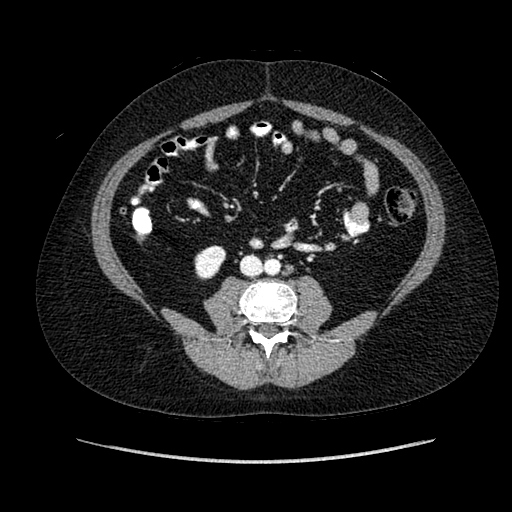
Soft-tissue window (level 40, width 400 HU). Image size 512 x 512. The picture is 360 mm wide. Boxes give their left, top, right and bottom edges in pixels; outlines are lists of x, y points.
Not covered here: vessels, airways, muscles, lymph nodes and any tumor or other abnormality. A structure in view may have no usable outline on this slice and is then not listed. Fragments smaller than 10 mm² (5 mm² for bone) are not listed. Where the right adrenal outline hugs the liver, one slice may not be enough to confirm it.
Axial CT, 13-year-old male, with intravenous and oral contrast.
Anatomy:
The small intestine is at outline (214, 132) (219, 132) (222, 136) (214, 148) (219, 163) (217, 174) (211, 176) (203, 170) (202, 160) (206, 148) (202, 144) (170, 157) (167, 160) (168, 163) (164, 171) (164, 181) (156, 187) (149, 188) (139, 204) (148, 209) (150, 222) (150, 237) (147, 241) (141, 243) (134, 229) (134, 207) (128, 202) (128, 198) (133, 194) (149, 164) (160, 158) (160, 142) (177, 136) (190, 138); outline (193, 197) (199, 198) (204, 202) (208, 214) (190, 211) (186, 207) (188, 200); left=226, top=126, right=240, bottom=139; left=247, top=235, right=263, bottom=248; outline (258, 120) (266, 120) (273, 128) (283, 132) (292, 144) (291, 152) (285, 153) (279, 146) (272, 145) (270, 135) (266, 132) (256, 136) (251, 135) (248, 126) (251, 123); outline (295, 121) (322, 131) (330, 128) (343, 137) (355, 141) (356, 149) (366, 154) (378, 171) (378, 184) (371, 192) (370, 198) (369, 228) (352, 242) (328, 253) (309, 252) (292, 245) (273, 248) (270, 243) (275, 237) (286, 233) (282, 224) (293, 213) (299, 221) (297, 238) (300, 241) (323, 245) (337, 239) (339, 232) (346, 229) (341, 216) (347, 201) (352, 198) (354, 204) (368, 187) (368, 181) (364, 169) (344, 151) (339, 150) (336, 153) (337, 164) (333, 165) (327, 156) (327, 149) (332, 146) (325, 139) (314, 143) (297, 135) (292, 127). The large intestine is at left=118, top=206, right=128, bottom=215; outline (391, 185) (416, 190) (419, 193) (420, 209) (418, 215) (413, 220) (407, 223) (395, 225) (388, 218) (384, 208) (383, 194) (386, 188). Right kidney at outline (215, 245) (221, 246) (224, 249) (225, 256) (216, 273) (209, 278) (202, 279) (197, 274) (195, 259) (198, 254) (204, 249). The bones are at outline (258, 282) (275, 282) (284, 284) (291, 289) (296, 298) (294, 301) (296, 310) (288, 319) (282, 322) (252, 322) (243, 312) (240, 306) (240, 299) (252, 284); outline (250, 330) (260, 333) (268, 339) (284, 331) (287, 331) (289, 333) (287, 335) (286, 341) (276, 342) (272, 346) (272, 349) (269, 355) (267, 356) (263, 345) (259, 342) (256, 343) (252, 339) (249, 333). Skin surface at outline (229, 58) (329, 62) (373, 78) (399, 97) (444, 149) (479, 211) (493, 249) (499, 286) (497, 310) (489, 337) (476, 359) (452, 382) (406, 405) (347, 417) (259, 414) (185, 419) (129, 407) (103, 397) (75, 379) (56, 359) (38, 319) (36, 272) (52, 219) (82, 159) (108, 123) (141, 93) (184, 68).